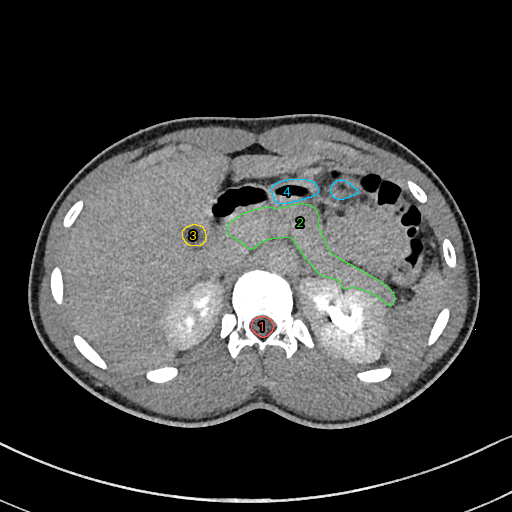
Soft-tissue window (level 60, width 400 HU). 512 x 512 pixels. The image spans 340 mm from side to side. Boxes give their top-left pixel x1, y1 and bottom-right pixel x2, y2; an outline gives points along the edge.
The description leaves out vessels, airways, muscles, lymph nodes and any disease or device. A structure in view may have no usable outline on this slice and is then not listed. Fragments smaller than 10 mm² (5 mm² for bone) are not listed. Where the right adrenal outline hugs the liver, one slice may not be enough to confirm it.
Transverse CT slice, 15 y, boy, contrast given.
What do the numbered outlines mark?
1: vertebral canal
2: pancreas
3: gallbladder
4: stomach
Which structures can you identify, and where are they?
Liver: outline [251, 154, 317, 156, 318, 159, 262, 178, 245, 177, 235, 181, 228, 173, 214, 192, 203, 219, 186, 223, 180, 230, 182, 242, 205, 256, 207, 271, 174, 294, 161, 312, 160, 333, 164, 342, 173, 349, 174, 358, 140, 372, 112, 365, 79, 332, 68, 313, 63, 266, 68, 236, 74, 223, 101, 189, 150, 166, 196, 156, 238, 158]
Right kidney: outline [206, 279, 216, 279, 223, 287, 224, 301, 219, 316, 208, 335, 201, 342, 182, 349, 172, 347, 165, 340, 162, 332, 164, 311, 178, 294]
Gallbladder: outline [192, 224, 200, 225, 205, 230, 205, 241, 200, 245, 189, 245, 182, 238, 182, 230, 185, 227]
Duodenum: outline [244, 183, 258, 183, 265, 186, 269, 190, 273, 205, 261, 205, 240, 212, 224, 226, 223, 230, 226, 235, 224, 239, 218, 240, 213, 238, 208, 231, 206, 218, 214, 196, 228, 187, 235, 187]
Pancreas: outline [300, 203, 309, 204, 317, 211, 319, 228, 330, 252, 385, 284, 394, 295, 391, 305, 367, 291, 355, 287, 343, 288, 336, 279, 319, 274, 290, 237, 267, 239, 250, 249, 226, 232, 227, 225, 244, 212]
Vertebral canal: outline [260, 316, 265, 316, 269, 318, 273, 324, 272, 331, 267, 336, 264, 337, 259, 336, 251, 329, 252, 321]
Stomach: outline [287, 179, 311, 180, 316, 184, 318, 192, 317, 194, 311, 197, 307, 197, 297, 201, 288, 203, 277, 203, 272, 196, 271, 187, 275, 183]; outline [339, 179, 345, 180, 350, 183, 358, 190, 358, 192, 354, 195, 343, 199, 333, 197, 330, 192, 330, 188, 331, 185, 336, 180]
Left kidney: outline [306, 277, 330, 280, 343, 290, 358, 290, 382, 302, 387, 314, 387, 336, 383, 350, 375, 361, 366, 364, 347, 363, 322, 348, 299, 300, 299, 283]
Small bowel: outline [374, 209, 388, 215, 397, 224, 404, 237, 403, 250, 390, 272, 384, 277, 335, 254, 330, 249, 325, 235, 326, 222, 330, 216, 350, 215]
Large bowel: outline [330, 170, 358, 174, 377, 173, 398, 183, 403, 191, 402, 196, 408, 202, 418, 206, 422, 216, 419, 234, 424, 243, 424, 253, 419, 274, 413, 285, 405, 287, 391, 280, 394, 267, 406, 246, 406, 238, 399, 224, 358, 186, 345, 178, 331, 177]
Spleen: outline [434, 262, 439, 266, 442, 279, 442, 304, 439, 312, 420, 345, 410, 355, 400, 360, 389, 361, 384, 354, 389, 334, 389, 316, 397, 307, 418, 293, 430, 266]
Bone: outline [55, 268, 59, 269, 62, 277, 63, 291, 61, 303, 58, 303, 54, 299, 51, 292, 50, 280, 51, 274]; outline [79, 201, 82, 202, 82, 208, 73, 222, 66, 227, 63, 224, 65, 215, 71, 207]; outline [76, 335, 80, 336, 103, 360, 106, 365, 104, 368, 91, 362, 76, 347, 74, 343, 74, 336]; outline [162, 367, 173, 367, 177, 370, 177, 373, 175, 376, 166, 382, 154, 382, 147, 377, 148, 372]; outline [257, 269, 275, 273, 286, 281, 292, 298, 290, 315, 294, 320, 301, 320, 307, 328, 312, 347, 296, 338, 296, 350, 288, 357, 281, 346, 266, 344, 260, 349, 259, 344, 255, 342, 250, 346, 245, 345, 235, 357, 232, 357, 228, 349, 230, 335, 223, 338, 220, 335, 222, 318, 225, 314, 232, 314, 236, 321, 238, 319, 232, 304, 235, 284, 245, 273] with a hole [260, 314, 269, 316, 277, 324, 275, 331, 264, 342, 261, 342, 248, 327, 250, 320]; outline [383, 367, 389, 368, 390, 374, 381, 381, 365, 382, 357, 376, 360, 372]; x1=408 y1=181 x2=426 y2=202; outline [444, 309, 447, 309, 449, 312, 448, 320, 445, 327, 436, 340, 433, 343, 429, 344, 428, 340, 431, 330, 437, 317]; outline [445, 239, 449, 240, 455, 252, 456, 261, 453, 267, 447, 264, 443, 255, 443, 242]
Body surface (skin): outline [288, 114, 325, 114, 374, 128, 414, 153, 448, 190, 469, 230, 479, 272, 475, 321, 457, 356, 425, 390, 403, 406, 367, 423, 339, 429, 310, 427, 262, 409, 213, 425, 178, 427, 122, 411, 86, 390, 45, 349, 34, 329, 28, 304, 28, 281, 36, 241, 59, 194, 100, 152, 149, 126, 194, 116, 231, 116, 238, 119]